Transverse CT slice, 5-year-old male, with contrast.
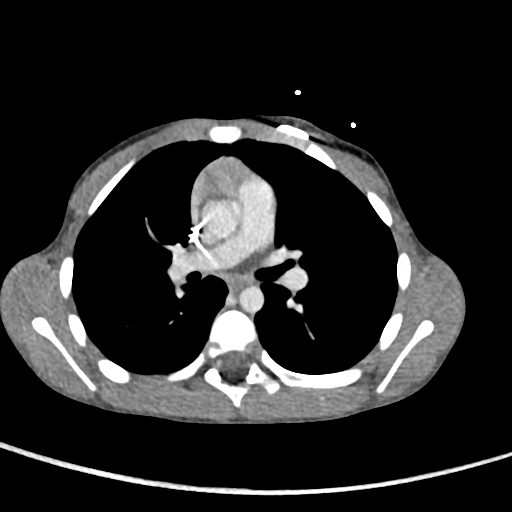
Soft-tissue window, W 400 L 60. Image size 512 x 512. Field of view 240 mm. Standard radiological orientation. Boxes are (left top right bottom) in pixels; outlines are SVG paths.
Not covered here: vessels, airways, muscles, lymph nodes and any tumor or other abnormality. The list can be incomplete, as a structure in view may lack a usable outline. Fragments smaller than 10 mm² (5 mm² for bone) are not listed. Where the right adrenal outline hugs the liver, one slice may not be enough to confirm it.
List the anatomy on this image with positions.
Right lung: outline M243 140L253 144L252 164L233 153L224 152L208 161L193 178L189 190V232L184 243L160 241L148 217H143L147 236L170 254L165 275L178 300L188 295L184 288L186 285L199 284L209 276L225 285L227 292L223 304L213 316L201 348L188 363L172 371L144 373L124 367L111 359L90 336L74 297V259L81 232L124 177L153 152L180 142H208L229 147Z
Thymus: (203 156 254 196)
Vertebral canal: (221 351 248 380)
Esophagus: (233 281 246 298)
Left lung: outline M243 140L287 146L336 172L367 201L389 231L395 247L393 304L370 349L347 367L325 373L294 371L281 365L260 340L256 315L266 303L265 284L286 290L285 309L301 317L303 328L313 342L316 337L308 325L304 304L298 297L310 283V274L301 263L305 252L300 247H290L283 238H279L281 211L278 193L238 154V144Z
Bone: outline M36 317H42L46 320L54 335L77 366L94 385L95 389H90L69 364L59 349L48 338L38 333L34 329L31 323L32 320Z; (59 258 73 297); (68 315 85 345); outline M130 162H132L130 167L97 207L91 213H89L88 211L92 202L102 188L123 167Z; (98 360 128 382); outline M201 354H203V361L191 375L176 380L169 379V377L173 374L189 366Z; outline M212 368H214L217 371L220 377V382L222 384H225L230 387H241L247 389L242 396L240 404L238 406L234 404L228 395L206 380L205 374L208 370Z; (209 310 255 357); (210 126 240 142); (246 364 279 393); outline M263 351H265L276 364L290 372L297 374L323 375L357 369L360 371V375L357 379L346 385L333 388L291 386L283 382L262 361L261 356Z; (305 144 335 167); (368 192 392 225); outline M424 320H429L433 324V329L429 334L420 339L411 348L401 361L383 390L381 392L377 391L379 385L386 377L398 356L413 337L418 326Z; outline M398 313L401 314L402 320L396 336L386 348L381 349L380 338L382 332L388 321L395 314Z; (397 253 410 289)
Body surface (skin): outline M256 116L304 120L360 147L379 164L411 228L452 270L463 292L465 309L461 329L435 374L421 388L398 401L340 419L214 427L108 411L75 401L51 389L32 371L1 331V276L52 240L60 229L70 195L80 176L98 157L118 143L150 128L184 119Z